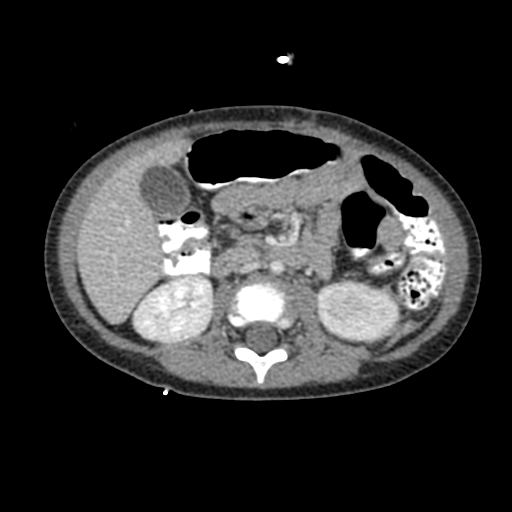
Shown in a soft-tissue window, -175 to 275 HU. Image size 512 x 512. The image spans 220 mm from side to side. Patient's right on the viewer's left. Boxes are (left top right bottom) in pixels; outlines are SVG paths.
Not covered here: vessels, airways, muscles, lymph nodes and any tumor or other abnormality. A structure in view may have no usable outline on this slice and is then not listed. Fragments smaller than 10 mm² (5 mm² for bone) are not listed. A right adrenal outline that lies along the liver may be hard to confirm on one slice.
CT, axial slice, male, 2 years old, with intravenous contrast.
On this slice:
Spinal canal: outline M257 323H265L270 325L276 334V341L274 345L266 351H256L252 349L247 345L245 340V335L248 328Z
Liver: outline M182 137H190L191 140L175 163L151 162L137 177V196L154 225L159 276L136 301L127 317L112 325L92 303L80 278L76 241L83 213L98 187L120 164L149 147Z; 19.2 cm²
Gallbladder: outline M153 164H162L173 168L181 177L187 188L189 200L185 207L177 213L171 215L154 214L145 207L141 200L138 190V181L143 171Z; 3.9 cm²
Pancreas: (236 234 262 245)
Duodenum: outline M254 245L284 246L299 249L305 257L306 265L304 267L297 268L280 260H260L241 265L223 277H216L212 274V263L224 251L234 247Z; 3.2 cm²
Small intestine: outline M347 147L361 152L356 163L365 186L344 192L337 201L339 241L333 248V269L327 280L318 278L308 263L300 244L303 228L296 211H275L266 227L247 231L210 208L211 198L222 188L235 184L264 186L291 177L308 176L342 162L347 156Z; outline M390 214L397 220L401 227L402 237L396 249L386 250L380 241L379 229L383 221Z; 15.6 cm²
Large intestine: outline M192 206H198L202 210L208 225L210 276L205 273L191 272L162 279L155 219L158 217L171 218Z; outline M231 127H275L308 132L338 142L343 146L345 156L316 171L272 183L236 182L216 189L196 187L184 171V152L195 137Z; outline M366 152L389 160L416 183L439 228L447 256L445 278L434 302L422 311H409L401 305L396 292L397 272L383 279L371 278L362 263L350 257L342 239L339 203L343 195L367 187L358 164V157Z with a hole M389 213L399 220L404 231L400 247L392 252H386L378 244L379 226Z; 39.1 cm²
Right kidney: outline M187 275L205 276L211 284L212 313L206 327L194 337L174 343H160L142 337L132 323L137 304L158 286Z; 8.0 cm²
Left kidney: outline M343 281L358 282L389 294L400 311L396 324L380 337L367 341L343 338L330 333L318 316L317 294L322 287Z; 7.3 cm²
Bones: outline M254 284H268L283 295V308L279 317L287 318L290 321V324L287 327H280L275 321L261 319L247 321L241 325H235L231 322L229 317L230 315L234 317L240 315L236 307L238 302L236 299L237 293L243 287Z; outline M238 347L247 348L260 357H263L272 350L282 349L285 351L287 357L282 361H277L273 363L266 371L263 380L260 383L257 380V374L253 366L247 361L238 359L236 356L235 350Z
Skin surface: outline M247 105L309 108L363 122L412 149L454 189L477 232L481 273L470 317L456 341L440 358L405 379L358 393L271 401L212 399L175 393L132 377L96 357L66 328L48 290L44 248L52 210L72 175L103 147L154 122L196 110Z